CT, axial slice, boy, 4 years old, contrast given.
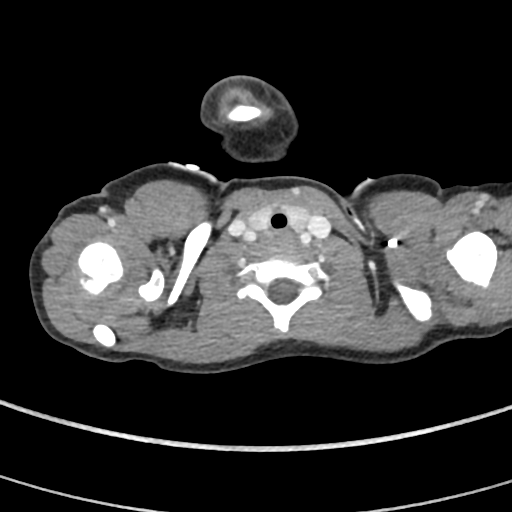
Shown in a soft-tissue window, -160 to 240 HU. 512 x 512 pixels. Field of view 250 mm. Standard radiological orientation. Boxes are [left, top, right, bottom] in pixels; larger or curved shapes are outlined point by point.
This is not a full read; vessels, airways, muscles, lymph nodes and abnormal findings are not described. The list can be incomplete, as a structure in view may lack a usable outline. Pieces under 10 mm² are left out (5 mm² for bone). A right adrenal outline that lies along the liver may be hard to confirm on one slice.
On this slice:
[{"structure": "spinal canal", "location": ["outline 276,279 288,279 297,284 297,297 291,303 285,306 276,305 268,297 268,285 273,280"]},
{"structure": "esophagus", "location": ["[277, 233, 293, 249]"]},
{"structure": "skeleton", "location": ["outline 97,242 105,243 115,250 121,263 122,274 118,279 109,282 101,291 95,294 87,290 81,283 80,281 82,279 85,282 92,278 82,271 78,260 80,254 87,246", "[93, 324, 114, 346]", "outline 155,270 158,270 163,277 163,287 161,293 154,300 147,301 140,295 138,290 140,286 146,284 150,280", "outline 204,222 209,224 210,226 207,241 188,274 177,298 174,302 169,304 168,299 182,266 186,239 196,227", "[229, 106, 260, 120]", "outline 272,259 291,262 297,266 317,263 327,277 319,277 315,268 308,270 313,279 311,285 317,287 321,293 317,298 304,303 292,314 286,331 282,331 274,325 273,316 259,301 248,295 240,298 237,294 242,288 254,284 260,287 266,297 274,304 287,305 291,303 306,287 303,283 285,276 275,277 267,283 261,282 256,278 256,272 253,269 239,274 250,264 266,262", "outline 399,285 423,292 429,298 431,314 427,319 420,320 416,318 410,311 398,288", "outline 472,232 480,232 486,235 492,241 496,249 495,267 488,284 485,287 464,279 447,258 447,252 461,238"]},
{"structure": "outer skin contour", "location": ["outline 232,76 263,80 275,87 290,104 297,127 292,144 275,163 275,167 283,171 339,189 399,173 420,175 449,185 510,181 510,330 487,337 452,341 419,357 393,364 289,357 218,373 181,373 138,361 104,361 80,353 51,336 34,307 29,268 34,249 53,220 74,200 152,164 183,163 219,176 242,172 244,166 208,129 201,116 202,101 208,90"]}]